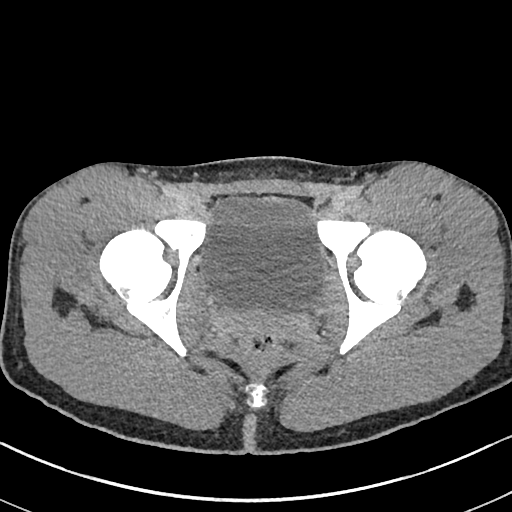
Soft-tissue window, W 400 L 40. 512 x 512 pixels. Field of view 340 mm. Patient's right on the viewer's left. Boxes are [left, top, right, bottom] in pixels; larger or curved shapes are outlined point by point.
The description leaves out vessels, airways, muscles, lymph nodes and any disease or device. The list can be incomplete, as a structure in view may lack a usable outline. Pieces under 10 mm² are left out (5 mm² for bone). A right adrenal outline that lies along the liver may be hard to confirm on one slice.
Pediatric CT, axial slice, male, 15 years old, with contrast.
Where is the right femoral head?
Outline 127,231 143,231 157,238 163,244 161,258 171,268 171,277 163,290 155,297 141,303 125,301 100,269 100,260 107,244.
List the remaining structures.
Urinary bladder: outline 236,196 288,198 302,203 316,215 317,236 324,255 325,286 321,302 314,312 293,317 264,316 222,309 210,300 201,275 202,251 219,203
Rectum: outline 255,332 275,332 283,338 285,342 284,356 282,360 273,367 260,370 253,367 244,358 240,349 240,339 243,336
Left femoral head: outline 385,230 411,237 419,245 425,257 422,276 402,301 393,304 383,304 373,300 354,280 355,272 362,263 358,253 360,246 370,236
Other bones: outline 166,219 189,219 205,224 204,238 188,258 182,286 176,301 176,326 179,338 185,348 183,356 146,324 132,315 126,307 128,304 141,304 154,298 164,300 175,287 179,266 178,250 173,250 154,230 160,221; [252, 385, 264, 406]; outline 324,219 365,223 370,232 347,255 346,273 349,286 362,301 372,300 383,305 398,304 400,306 396,314 376,326 342,354 340,347 347,332 349,304 339,275 336,257 319,237 317,223
Outer skin contour: outline 251,156 289,156 342,166 413,160 441,168 489,195 510,224 511,232 511,382 435,417 357,445 284,455 210,455 133,443 86,427 30,397 1,374 1,306 6,293 10,242 20,214 35,196 65,176 104,162 186,167